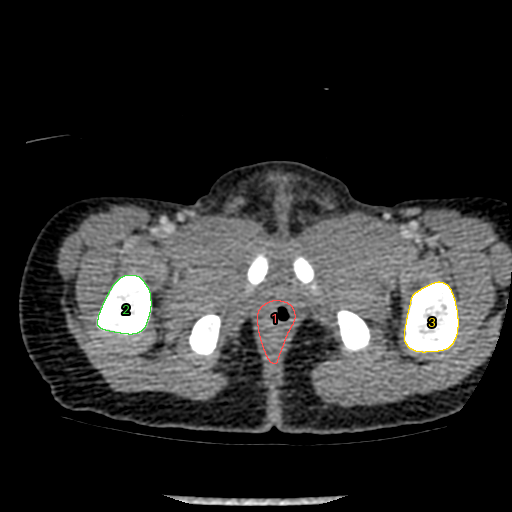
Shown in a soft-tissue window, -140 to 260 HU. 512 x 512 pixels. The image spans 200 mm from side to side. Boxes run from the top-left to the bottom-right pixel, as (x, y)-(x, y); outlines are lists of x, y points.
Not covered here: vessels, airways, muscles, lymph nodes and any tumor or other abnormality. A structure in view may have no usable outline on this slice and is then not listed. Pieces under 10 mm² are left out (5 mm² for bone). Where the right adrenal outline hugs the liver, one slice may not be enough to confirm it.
Axial CT image, 3 y, boy, with intravenous and oral contrast.
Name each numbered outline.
1: rectum
2: upper right femur
3: upper left femur
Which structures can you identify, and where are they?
[{"structure": "rectum", "location": ["(257, 300)-(295, 363)"]},
{"structure": "upper right femur", "location": ["(97, 275)-(151, 334)"]},
{"structure": "upper left femur", "location": ["outline (438, 281) (447, 284) (453, 294) (458, 318) (457, 334) (453, 343) (446, 349) (415, 351) (409, 348) (404, 341) (404, 329) (410, 300) (415, 292)"]},
{"structure": "remaining bones", "location": ["(189, 314)-(220, 355)", "(248, 255)-(267, 284)", "(294, 257)-(313, 283)", "(337, 310)-(369, 350)"]},
{"structure": "body surface (skin)", "location": ["outline (267, 161) (290, 161) (311, 166) (333, 176) (357, 196) (373, 203) (484, 197) (510, 210) (507, 214) (511, 277) (506, 304) (510, 304) (510, 308) (489, 359) (466, 400) (449, 415) (428, 423) (338, 436) (231, 435) (157, 429) (75, 411) (60, 403) (32, 363) (19, 323) (19, 292) (24, 267) (46, 222) (65, 206) (91, 197) (190, 200) (226, 173)"]}]